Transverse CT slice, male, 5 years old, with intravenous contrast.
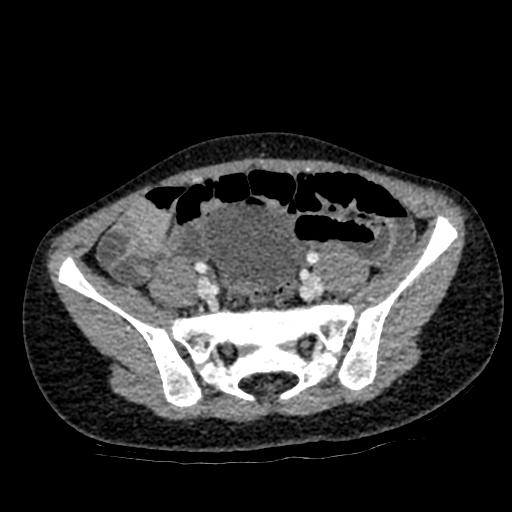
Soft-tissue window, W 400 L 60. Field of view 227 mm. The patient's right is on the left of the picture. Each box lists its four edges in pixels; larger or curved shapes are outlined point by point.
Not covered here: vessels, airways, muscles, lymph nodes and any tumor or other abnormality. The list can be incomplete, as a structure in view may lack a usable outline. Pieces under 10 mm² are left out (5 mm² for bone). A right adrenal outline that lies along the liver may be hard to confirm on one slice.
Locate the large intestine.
Outline (218, 272) (238, 282) (251, 285) (270, 284) (295, 273) (297, 275) (298, 285) (293, 296) (287, 300) (281, 302) (255, 302) (247, 300) (223, 286) (218, 278).
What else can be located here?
- Small intestine: outline (253, 168) (348, 170) (376, 180) (397, 197) (413, 218) (415, 241) (411, 255) (397, 267) (384, 268) (356, 257) (334, 242) (302, 252) (292, 238) (287, 220) (279, 212) (266, 205) (240, 204) (212, 209) (206, 214) (201, 230) (208, 257) (205, 261) (163, 261) (153, 268) (149, 280) (139, 287) (119, 283) (99, 263) (96, 248) (102, 234) (152, 186) (195, 183) (211, 176)
- Urinary bladder: outline (242, 206) (267, 208) (286, 222) (291, 240) (299, 253) (299, 263) (294, 271) (274, 281) (249, 283) (225, 274) (217, 266) (204, 243) (205, 221) (212, 212)
- Skeleton: outline (68, 257) (72, 259) (86, 281) (102, 297) (136, 320) (165, 331) (178, 355) (189, 368) (200, 390) (200, 397) (195, 403) (189, 406) (179, 406) (168, 401) (160, 372) (148, 343) (126, 318) (58, 280) (59, 270); outline (325, 304) (350, 305) (354, 311) (339, 351) (332, 354) (336, 362) (316, 383) (286, 399) (280, 396) (299, 382) (295, 373) (281, 369) (255, 371) (243, 376) (237, 387) (253, 397) (245, 400) (216, 389) (206, 381) (187, 347) (172, 333) (176, 320) (201, 315) (284, 312) with a hole (304, 332) (314, 332) (319, 341) (314, 357) (306, 362) (292, 352) (291, 343) with a hole (226, 340) (235, 343) (240, 351) (240, 357) (229, 369) (213, 362) (209, 355) (217, 342); outline (439, 216) (447, 219) (455, 229) (456, 237) (398, 294) (382, 324) (376, 354) (375, 375) (370, 383) (360, 389) (351, 389) (341, 382) (338, 375) (353, 343) (357, 321) (365, 310) (376, 306) (394, 292) (415, 267) (429, 243)
- Outer skin contour: outline (258, 132) (300, 134) (332, 143) (380, 164) (443, 183) (472, 205) (493, 244) (503, 290) (499, 331) (483, 369) (467, 388) (427, 415) (392, 431) (352, 441) (194, 454) (121, 447) (81, 433) (47, 401) (33, 376) (26, 354) (22, 323) (24, 293) (39, 244) (60, 221) (176, 152) (213, 138)